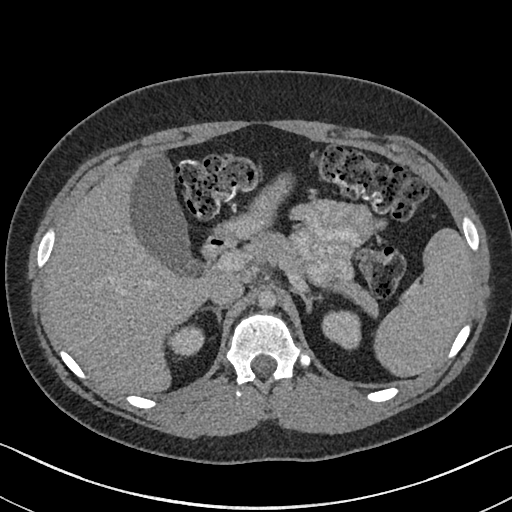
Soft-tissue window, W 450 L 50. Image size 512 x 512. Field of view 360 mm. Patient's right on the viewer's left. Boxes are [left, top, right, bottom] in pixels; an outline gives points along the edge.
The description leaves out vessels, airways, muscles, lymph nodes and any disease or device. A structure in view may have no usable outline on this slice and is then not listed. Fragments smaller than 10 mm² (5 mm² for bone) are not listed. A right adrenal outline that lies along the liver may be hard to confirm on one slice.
Axial CT, male, 13 years old, with contrast.
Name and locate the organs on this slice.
Liver: outline 136,157 143,159 131,180 127,213 139,244 179,278 196,280 210,269 231,273 235,281 208,297 167,334 163,344 170,374 167,388 149,393 121,393 95,382 55,341 46,318 42,276 56,241 75,208 108,173; [243, 244, 260, 258]
Gallbladder: outline 154,153 165,154 171,162 173,186 187,225 191,253 204,265 202,275 197,278 182,277 164,266 143,246 132,227 129,214 132,183 142,162
Right kidney: [168, 325, 204, 357]
Large intestine: outline 206,153 238,153 246,156 257,168 258,183 255,188 245,193 238,191 233,199 219,208 214,219 202,224 197,222 185,207 176,182 174,166 184,158 200,160; outline 326,144 357,146 374,160 398,165 413,172 426,183 426,198 407,221 395,221 387,215 377,215 368,203 346,199 337,186 318,177 308,160 311,150; [352, 234, 407, 300]
Right adrenal gland: outline 205,306 220,307 220,326 218,323 217,315 213,310 199,310 201,307
Duodenum: [200, 234, 237, 263]
Stomach: outline 286,171 296,175 296,185 292,193 283,202 274,223 269,228 241,241 230,234 213,232 219,222 246,211 252,198 263,190 276,175
Pancreas: outline 266,230 274,230 287,238 298,253 303,263 306,276 305,278 298,273 285,273 271,263 257,261 262,257 262,251 252,243 250,238 255,234; outline 337,280 355,281 361,285 374,298 378,305 377,318 374,319 350,298 335,292 332,287
Spinal canal: [251, 355, 276, 377]
Small intestine: outline 319,198 364,204 374,216 385,217 390,222 388,227 375,231 352,249 350,259 355,276 348,280 336,279 327,289 320,289 308,281 304,261 290,238 304,222 300,219 291,220 289,210
Left adrenal gland: outline 288,286 292,287 302,294 309,292 315,297 317,297 320,293 323,298 313,300 312,312 311,314 308,314 306,312 306,304 301,296 291,292
Left kidney: [320, 308, 362, 350]
Spleen: outline 443,228 457,231 469,253 472,277 467,312 451,345 439,360 416,375 394,375 381,365 374,353 376,331 384,318 421,285 425,274 424,251 433,235
Bones: [37, 231, 53, 265]; outline 61,352 65,352 71,357 82,371 84,376 83,377 77,375 70,369 63,360; [127, 396, 154, 408]; outline 255,315 277,318 287,328 293,344 299,350 290,377 276,379 274,372 277,368 277,361 262,350 250,362 249,366 254,378 250,381 238,383 236,369 227,354 232,346 232,338 237,326 243,320; [301, 355, 309, 364]; [368, 388, 397, 401]; outline 466,326 469,327 469,332 465,341 456,353 450,356 449,353 456,337 460,331; [463, 218, 478, 249]
Skin surface: outline 242,70 337,74 375,82 406,94 450,126 493,183 511,225 510,334 477,388 438,422 383,445 330,459 252,461 230,465 195,463 140,451 92,431 55,405 26,367 10,323 2,265 14,211 40,163 74,126 128,92 175,78